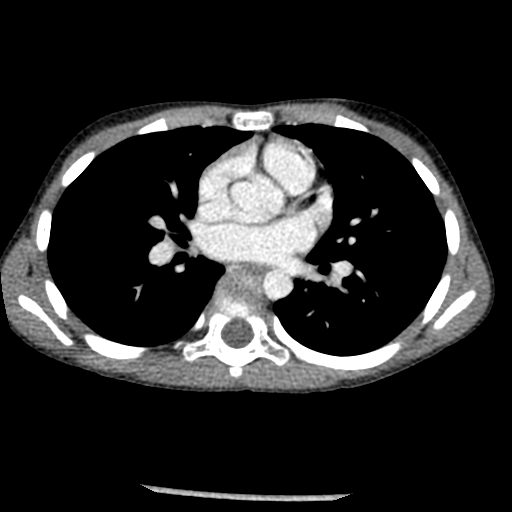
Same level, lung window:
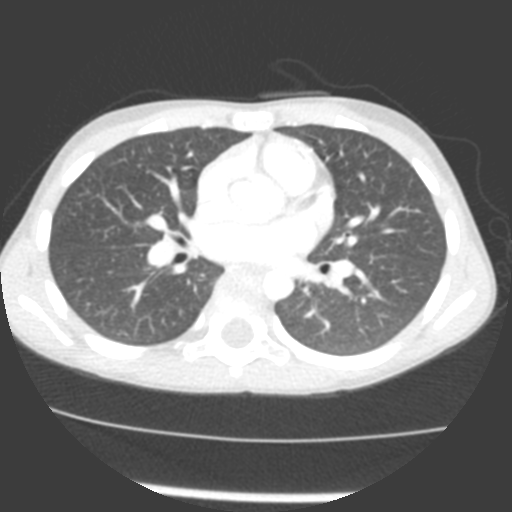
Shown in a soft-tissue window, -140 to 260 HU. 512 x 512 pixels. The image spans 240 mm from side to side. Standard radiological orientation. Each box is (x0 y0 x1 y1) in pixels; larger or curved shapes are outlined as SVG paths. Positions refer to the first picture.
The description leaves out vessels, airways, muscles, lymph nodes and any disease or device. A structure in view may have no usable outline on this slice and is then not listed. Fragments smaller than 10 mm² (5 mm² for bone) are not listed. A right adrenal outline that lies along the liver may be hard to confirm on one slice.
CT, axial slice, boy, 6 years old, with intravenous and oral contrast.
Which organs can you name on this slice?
Right lung, heart, spinal canal, esophagus and left lung.
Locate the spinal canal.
At (222 318 252 347).
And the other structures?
- Right lung: outline M188 126H222L250 135L221 153L199 175L193 215L188 217L181 212L178 215L188 232L183 238L184 247L175 237L177 233L168 228L159 214L147 219L153 228L163 232V237L149 249L147 261L160 267L169 264L177 253L185 252L190 258L200 256L219 264L223 272L193 324L180 336L155 345H129L114 341L86 324L66 302L54 281L48 263L54 210L65 190L106 150L134 136Z with a hole M183 262L185 270L175 273L173 266Z
- Heart: outline M258 133L277 134L305 146L321 164L331 188L332 209L325 231L302 257L285 265L267 266L250 260L218 261L204 253L193 239L200 175L227 151Z
- Esophagus: (237 263 264 279)
- Left lung: outline M302 124L357 130L390 145L413 167L430 192L443 222L447 246L445 263L425 305L393 338L363 353L333 355L312 349L288 333L273 309L278 300L292 291L298 279L340 288L342 280L355 270L348 260L340 259L330 264L327 273H322L307 259L332 223L334 189L324 165L313 150L300 140L275 130L278 126Z
- Bones: outline M21 295L34 301L57 328L71 341V343L69 345L63 343L42 319L22 307L18 300V298Z; (36 211 50 250); (45 281 66 318); (62 152 93 185); outline M87 335L97 336L105 340L125 346L142 348L143 350L136 357L133 358H111L102 355L94 350L85 338Z; (139 118 167 133); outline M224 299L230 303H242L247 307L249 316L258 317L263 321L268 337L287 351L288 357L284 363L278 365L266 357L258 356L242 365L240 367L241 373L234 376L230 373L231 366L214 355H201L192 360L186 359L184 348L188 344L202 340L209 331V321L212 316L216 313L223 314L225 312V309H221Z with a hole M234 318L244 319L254 332L252 340L242 348H231L220 336L223 326Z; (196 315 204 328); (234 111 273 129); outline M274 317L277 318L282 328L292 339L302 346L321 354L337 357H349L367 354L395 343L399 344V347L385 361L368 368L343 370L318 365L300 358L279 339L273 327Z; (335 115 366 130); (413 158 439 194); outline M446 275H448L450 279L448 290L438 310L429 320L424 323L423 319L426 306L438 284Z; outline M471 290L475 293L471 301L442 327L437 329L435 328V322L447 308L460 296Z; (445 210 459 254)
- Skin surface: outline M302 98H340L385 108L414 124L434 145L457 184L493 277L491 307L474 330L431 357L383 379L356 387L313 393L200 392L145 386L57 361L35 350L18 336L1 303V247L21 222L60 152L81 130L113 112L153 103L212 101L255 104Z